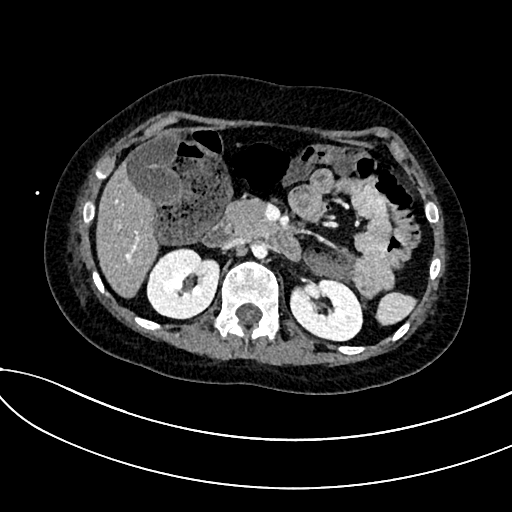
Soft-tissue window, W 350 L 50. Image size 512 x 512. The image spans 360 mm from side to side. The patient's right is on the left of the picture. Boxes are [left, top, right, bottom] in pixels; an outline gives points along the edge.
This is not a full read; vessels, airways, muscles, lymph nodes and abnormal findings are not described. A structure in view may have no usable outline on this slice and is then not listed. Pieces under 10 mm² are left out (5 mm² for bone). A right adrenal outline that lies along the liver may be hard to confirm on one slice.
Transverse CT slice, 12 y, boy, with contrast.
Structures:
[{"structure": "liver", "location": ["outline 124,160 132,187 155,206 151,230 158,244 155,259 131,298 122,297 112,288 100,267 96,249 100,199 110,178"]},
{"structure": "gallbladder", "location": ["outline 165,133 172,134 177,141 168,166 179,179 184,190 184,196 181,200 154,203 141,194 132,183 127,170 127,159 136,148"]},
{"structure": "right kidney", "location": ["outline 176,249 193,250 201,259 212,259 219,265 213,299 205,309 187,319 171,318 160,314 149,301 146,293 148,278 155,264 164,255"]},
{"structure": "large intestine", "location": ["outline 204,129 215,130 221,136 222,159 231,179 232,197 219,218 197,241 183,245 162,244 153,231 152,220 156,208 180,203 186,196 184,184 170,166 178,147 175,132", "outline 310,144 356,146 362,149 363,152 355,158 354,170 349,175 340,176 336,174 329,164 319,162 314,165 307,179 284,186 281,182 288,169 290,159 295,158 303,147", "[303, 246, 354, 281]"]},
{"structure": "duodenum", "location": ["[202, 217, 233, 247]", "[269, 233, 301, 261]"]},
{"structure": "pancreas", "location": ["[225, 198, 279, 240]"]},
{"structure": "small intestine", "location": ["[230, 143, 289, 191]", "outline 365,152 377,158 405,186 413,200 421,234 414,253 395,273 393,288 372,299 360,295 354,283 355,259 363,254 354,247 353,238 366,227 369,219 355,213 346,194 323,193 322,199 328,201 332,208 317,223 298,216 287,199 294,186 306,184 320,168 329,169 336,179 351,176 355,173 357,158", "[290, 220, 305, 228]"]},
{"structure": "spinal canal", "location": ["[236, 304, 261, 324]"]},
{"structure": "left kidney", "location": ["outline 321,279 334,280 344,284 359,302 362,325 360,330 346,341 319,337 303,327 292,314 290,297 292,290 297,285 302,286 319,314 329,316 334,312 331,300 318,287 318,281"]},
{"structure": "spleen", "location": ["[375, 292, 417, 325]"]},
{"structure": "bones", "location": ["[83, 205, 93, 223]", "[93, 272, 103, 292]", "[135, 318, 159, 329]", "outline 246,262 261,265 270,271 275,278 278,316 277,328 272,338 266,334 252,337 254,330 259,326 263,313 250,300 240,304 235,309 237,324 242,335 232,333 229,330 225,335 222,335 216,326 216,320 222,310 224,281 232,269", "[339, 346, 363, 353]", "[392, 324, 408, 339]", "[426, 202, 437, 221]", "[430, 259, 439, 278]"]},
{"structure": "skin surface", "location": ["outline 198,74 231,74 286,86 354,90 386,102 411,123 455,193 469,242 469,288 463,319 452,342 435,360 419,371 386,385 346,395 310,395 243,383 201,383 162,377 106,355 72,326 52,294 44,264 46,222 58,181 82,143 110,118 159,86"]}]